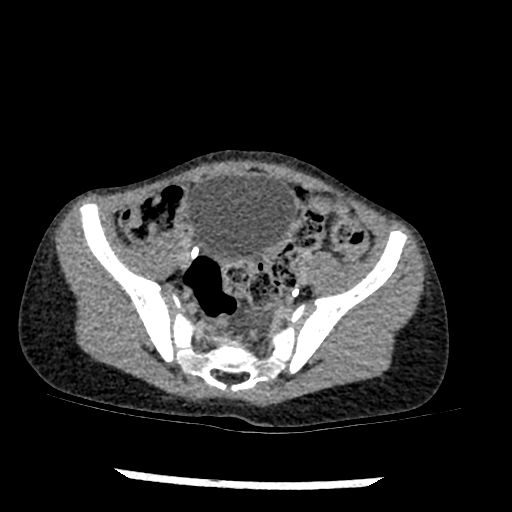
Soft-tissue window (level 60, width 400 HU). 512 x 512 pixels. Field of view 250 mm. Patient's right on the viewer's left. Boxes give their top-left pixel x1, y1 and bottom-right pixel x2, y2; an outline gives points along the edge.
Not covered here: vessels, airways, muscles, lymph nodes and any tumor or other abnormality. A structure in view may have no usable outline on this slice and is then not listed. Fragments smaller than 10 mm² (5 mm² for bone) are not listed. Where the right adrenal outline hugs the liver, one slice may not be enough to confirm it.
Axial CT image, male aged 4, IV contrast given.
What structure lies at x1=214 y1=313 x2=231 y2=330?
Rectum.
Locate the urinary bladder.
Outline [242, 171, 262, 172, 278, 178, 290, 187, 297, 200, 297, 214, 289, 231, 261, 257, 251, 260, 222, 257, 207, 251, 188, 215, 189, 197, 195, 186, 223, 174].
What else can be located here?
Small intestine: outline [174, 182, 186, 182, 190, 188, 186, 212, 193, 236, 191, 238, 166, 236, 146, 245, 127, 238, 117, 221, 121, 211, 159, 188]; x1=310 y1=193 x2=350 y2=213
Large intestine: outline [294, 184, 308, 191, 308, 206, 316, 212, 326, 215, 355, 213, 369, 235, 367, 251, 350, 262, 344, 262, 325, 250, 309, 251, 295, 262, 299, 286, 289, 293, 293, 301, 291, 304, 260, 312, 245, 302, 234, 314, 221, 311, 210, 320, 206, 318, 181, 283, 185, 269, 200, 254, 242, 262, 256, 262, 264, 258, 290, 233, 297, 221, 300, 206]
Skeleton: outline [84, 204, 96, 205, 105, 238, 119, 261, 132, 273, 154, 282, 159, 287, 159, 293, 167, 307, 170, 319, 169, 330, 173, 349, 171, 361, 166, 361, 154, 345, 129, 294, 89, 248, 81, 220, 80, 208]; x1=173 y1=296 x2=180 y2=307; outline [177, 314, 182, 315, 193, 327, 189, 346, 196, 355, 208, 354, 227, 345, 239, 347, 259, 360, 269, 358, 275, 349, 274, 336, 290, 327, 294, 331, 291, 354, 283, 362, 284, 367, 274, 377, 258, 381, 250, 388, 235, 391, 231, 388, 232, 386, 248, 380, 250, 373, 244, 370, 227, 371, 212, 368, 209, 374, 225, 385, 225, 388, 221, 389, 210, 385, 201, 376, 184, 370, 177, 359, 176, 354, 181, 349, 176, 346, 173, 335]; outline [393, 231, 400, 231, 406, 236, 406, 239, 391, 275, 377, 289, 342, 315, 315, 351, 298, 370, 292, 373, 289, 365, 296, 350, 297, 338, 304, 322, 317, 307, 314, 302, 321, 297, 346, 292, 365, 278, 379, 261, 390, 233]; x1=291 y1=305 x2=304 y2=322
Outer skin contour: outline [220, 150, 275, 152, 307, 162, 398, 215, 416, 230, 435, 269, 448, 325, 445, 372, 427, 401, 396, 414, 302, 427, 268, 428, 232, 419, 165, 415, 97, 403, 54, 388, 34, 370, 20, 344, 19, 310, 36, 250, 59, 211, 85, 192, 145, 180, 186, 160]